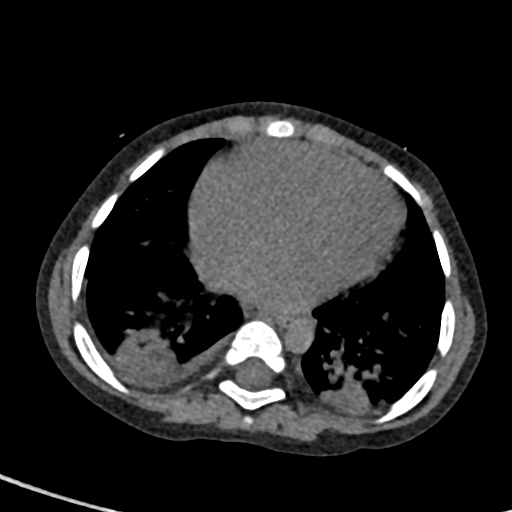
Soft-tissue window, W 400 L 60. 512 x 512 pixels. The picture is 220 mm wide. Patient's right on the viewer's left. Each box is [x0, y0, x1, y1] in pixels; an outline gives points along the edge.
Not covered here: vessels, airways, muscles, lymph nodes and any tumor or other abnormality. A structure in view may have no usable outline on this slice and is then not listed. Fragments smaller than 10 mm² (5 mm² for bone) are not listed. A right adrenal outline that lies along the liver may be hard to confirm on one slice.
Axial CT image, female, 3 years old.
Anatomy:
| Label | Position |
|---|---|
| Right lung | outline 215,138 221,139 222,144 201,166 183,203 186,234 183,242 146,237 134,244 134,258 145,266 144,270 152,282 155,276 150,270 156,258 152,245 165,241 176,247 192,273 185,273 179,265 177,269 186,280 197,284 197,292 194,295 175,295 155,285 155,300 140,302 132,309 122,311 135,320 134,325 122,326 114,336 105,334 90,318 88,311 86,267 96,233 122,195 154,165 185,144; about 23.2 cm² on this slice |
| Heart | outline 266,138 297,139 347,154 383,177 405,207 397,239 378,268 313,308 296,314 266,313 235,294 210,291 200,279 193,261 188,205 207,164 227,148; about 54.0 cm² on this slice |
| Spinal canal | [236, 359, 270, 390] |
| Esophagus | [276, 315, 308, 327] |
| Left lung | outline 320,332 327,336 330,347 327,352 321,352 317,356 319,360 319,366 325,373 327,386 316,391 312,387 304,373 304,370 302,368 302,360 314,343 318,340; outline 411,203 421,211 437,253 443,275 443,306 435,347 425,368 406,389 399,392 398,397 389,399 378,387 383,381 392,382 396,376 387,373 379,359 370,359 365,366 350,361 346,354 346,339 337,329 322,324 314,312 330,304 340,318 343,312 335,303 348,300 394,262 414,223 with a hole 386,309 390,312 390,323 382,329 378,316 with a hole 400,324 411,336 404,343 393,334 with a hole 365,326 372,332 367,344 379,345 400,358 380,358 359,346 355,340; [332, 335, 339, 344]; about 21.5 cm² on this slice |
| Skeleton | [72, 247, 88, 299]; outline 77,325 81,326 85,330 96,351 109,368 114,378 125,389 125,391 122,391 113,386 98,375 89,366 82,356 76,343 74,329; [92, 195, 116, 226]; outline 158,150 161,150 162,153 157,160 138,177 135,179 131,179 130,177 134,170 148,157; outline 226,381 230,381 239,388 248,392 259,392 263,390 280,389 284,393 284,396 280,399 264,403 253,409 246,408 220,388 220,384; outline 256,321 262,322 271,328 279,341 281,348 278,356 283,360 283,367 279,371 274,370 257,355 249,355 241,361 233,364 229,363 226,359 228,352 233,347 232,343 238,332 245,325; [267, 122, 293, 136]; outline 432,370 435,372 433,382 425,395 416,404 406,411 390,419 384,421 379,420 390,412 394,404 400,400 426,373; outline 387,166 391,166 409,182 419,194 420,202 384,171; [434, 231, 450, 275]; [438, 302, 454, 354] |
| Outer skin contour | outline 246,101 273,101 312,108 382,136 421,160 434,174 449,201 471,252 481,286 486,313 485,344 475,371 456,402 435,424 408,441 333,457 304,457 240,443 163,439 124,423 87,399 63,375 47,349 36,311 40,267 56,231 91,181 128,141 146,130 194,111 |